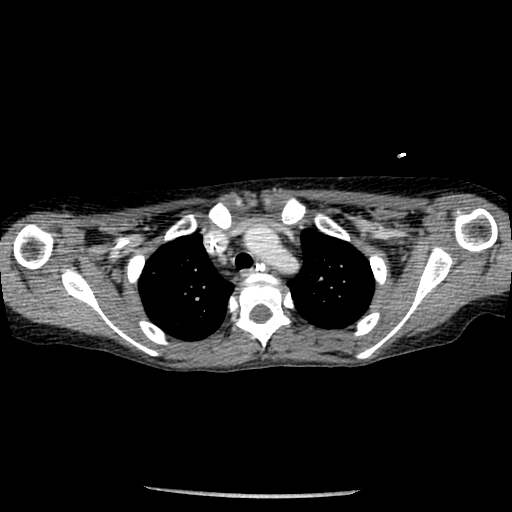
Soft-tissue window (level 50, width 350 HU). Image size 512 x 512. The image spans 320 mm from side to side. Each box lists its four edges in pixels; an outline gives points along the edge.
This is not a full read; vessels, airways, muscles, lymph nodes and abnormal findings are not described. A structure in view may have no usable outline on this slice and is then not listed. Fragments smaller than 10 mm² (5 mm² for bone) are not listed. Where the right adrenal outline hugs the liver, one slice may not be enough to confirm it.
Pediatric CT, axial slice, male aged 12, IV and oral contrast given.
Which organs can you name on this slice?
Spinal canal, right lung, left lung and esophagus.
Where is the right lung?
Outline (195, 234) (201, 237) (201, 244) (215, 270) (233, 288) (219, 326) (200, 339) (183, 339) (166, 332) (149, 317) (138, 285) (147, 261) (160, 247) (182, 236).
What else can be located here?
- Spinal canal: left=250, top=304, right=271, bottom=323
- Left lung: outline (305, 230) (346, 242) (369, 265) (373, 277) (369, 303) (354, 321) (343, 327) (315, 325) (299, 313) (294, 303) (289, 283) (302, 269) (304, 254) (301, 234)
- Esophagus: left=251, top=259, right=268, bottom=273
- Bones: left=13, top=225, right=52, bottom=268; outline (68, 270) (79, 275) (85, 281) (92, 291) (98, 307) (115, 327) (135, 342) (156, 352) (156, 355) (151, 355) (122, 337) (89, 304) (68, 293) (62, 281) (62, 275); left=127, top=255, right=144, bottom=282; outline (142, 321) (148, 322) (157, 327) (163, 333) (165, 343) (157, 343) (150, 339) (141, 328) (140, 322); outline (190, 215) (195, 220) (195, 228) (192, 231) (169, 239) (165, 238) (166, 233) (173, 226) (184, 216); left=209, top=203, right=231, bottom=226; left=230, top=297, right=237, bottom=310; outline (256, 273) (267, 274) (276, 280) (277, 282) (273, 287) (279, 291) (282, 313) (289, 320) (287, 324) (279, 326) (269, 336) (265, 345) (262, 345) (260, 340) (249, 331) (236, 324) (241, 317) (240, 295) (248, 286) (246, 281) (247, 278) (251, 274) with a hole (258, 303) (266, 305) (272, 312) (272, 316) (263, 324) (255, 323) (250, 320) (248, 316) (250, 310); left=282, top=199, right=304, bottom=224; left=284, top=293, right=292, bottom=307; outline (318, 216) (325, 217) (332, 221) (349, 236) (349, 239) (348, 240) (338, 237) (323, 231) (316, 224) (315, 219); outline (376, 312) (378, 314) (378, 318) (374, 326) (366, 333) (356, 335) (356, 332) (358, 330) (358, 323) (366, 316); outline (435, 248) (441, 249) (451, 259) (451, 263) (444, 278) (420, 300) (415, 309) (392, 335) (368, 356) (358, 357) (361, 353) (381, 341) (405, 317) (412, 306) (421, 276); left=370, top=256, right=386, bottom=283; left=455, top=208, right=497, bottom=251
- Skin surface: outline (289, 176) (435, 176) (472, 182) (493, 191) (503, 200) (510, 214) (511, 282) (510, 297) (505, 307) (499, 313) (475, 319) (455, 339) (443, 345) (353, 367) (171, 371) (93, 349) (30, 343) (14, 333) (1, 298) (0, 239) (1, 223) (16, 211) (57, 196) (188, 188)